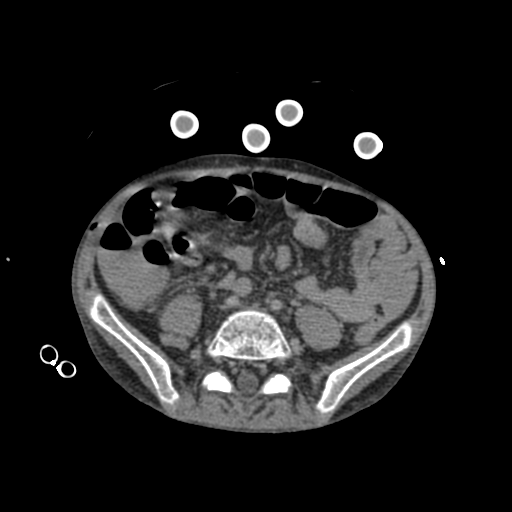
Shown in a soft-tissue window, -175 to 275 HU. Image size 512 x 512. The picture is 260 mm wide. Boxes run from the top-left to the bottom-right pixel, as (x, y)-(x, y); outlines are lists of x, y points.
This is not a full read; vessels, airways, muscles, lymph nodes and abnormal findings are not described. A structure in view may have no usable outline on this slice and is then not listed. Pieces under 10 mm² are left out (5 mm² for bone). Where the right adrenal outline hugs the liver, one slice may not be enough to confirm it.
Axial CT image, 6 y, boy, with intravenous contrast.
Structures:
[{"structure": "small intestine", "location": ["outline (165, 211) (183, 212) (183, 219) (189, 228) (203, 259) (199, 265) (188, 266) (172, 258) (160, 229) (160, 215)", "outline (232, 270) (235, 271) (235, 277) (237, 279) (245, 276) (250, 279) (251, 288) (247, 294) (240, 295) (229, 289) (221, 288) (218, 285) (218, 283)", "outline (232, 244) (249, 245) (255, 249) (251, 267) (248, 270) (240, 269) (231, 258) (226, 257) (224, 255) (224, 249)", "(275, 245)-(290, 271)", "outline (385, 213) (402, 228) (418, 267) (415, 293) (398, 317) (388, 321) (378, 303) (368, 319) (346, 322) (294, 288) (296, 280) (314, 275) (324, 292) (336, 287) (353, 291) (356, 284) (352, 240) (360, 229)", "outline (303, 216) (313, 218) (316, 220) (319, 226) (328, 236) (327, 242) (320, 249) (316, 249) (305, 245) (294, 236) (293, 230) (296, 221)"]},
{"structure": "large intestine", "location": ["outline (254, 170) (361, 194) (376, 201) (379, 212) (366, 225) (347, 230) (318, 217) (291, 216) (282, 201) (258, 197) (254, 198) (256, 216) (246, 222) (204, 210) (164, 209) (158, 216) (158, 229) (170, 257) (171, 273) (161, 300) (145, 312) (124, 307) (115, 300) (102, 278) (97, 247) (103, 230) (119, 215) (124, 201) (131, 194) (150, 184) (170, 179) (186, 180) (201, 174)", "outline (377, 312) (384, 317) (383, 326) (367, 345) (356, 345) (352, 338) (354, 332) (360, 325) (368, 322)"]},
{"structure": "bones", "location": ["outline (97, 296) (100, 296) (107, 303) (115, 317) (132, 335) (155, 352) (167, 364) (171, 386) (178, 396) (171, 402) (162, 401) (158, 397) (154, 389) (155, 385) (138, 357) (121, 340) (95, 321) (91, 316) (91, 308)", "outline (212, 372) (218, 372) (225, 377) (231, 386) (228, 392) (215, 389) (208, 389) (207, 386) (204, 384) (204, 379) (207, 375)", "outline (246, 311) (258, 312) (272, 319) (285, 342) (292, 348) (291, 354) (286, 357) (265, 358) (262, 356) (256, 359) (210, 353) (212, 342) (223, 324) (231, 316)", "outline (277, 374) (281, 374) (288, 379) (290, 384) (287, 390) (284, 392) (265, 393) (263, 391) (264, 386) (271, 378)", "outline (405, 323) (411, 329) (408, 345) (362, 373) (351, 383) (332, 409) (322, 411) (317, 405) (322, 398) (330, 374) (365, 356) (380, 346) (399, 326)"]},
{"structure": "skin surface", "location": ["outline (223, 153) (236, 158) (279, 156) (317, 166) (364, 195) (395, 208) (420, 236) (435, 274) (433, 313) (407, 369) (394, 386) (373, 404) (329, 425) (303, 431) (248, 433) (220, 430) (178, 421) (146, 405) (115, 382) (96, 359) (72, 295) (73, 262) (83, 236) (111, 198) (148, 172) (188, 156)"]}]